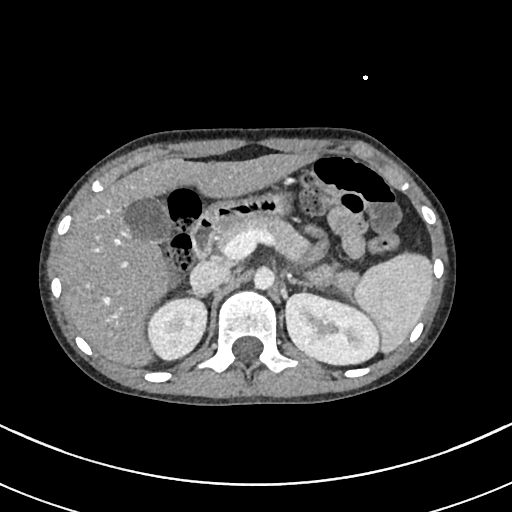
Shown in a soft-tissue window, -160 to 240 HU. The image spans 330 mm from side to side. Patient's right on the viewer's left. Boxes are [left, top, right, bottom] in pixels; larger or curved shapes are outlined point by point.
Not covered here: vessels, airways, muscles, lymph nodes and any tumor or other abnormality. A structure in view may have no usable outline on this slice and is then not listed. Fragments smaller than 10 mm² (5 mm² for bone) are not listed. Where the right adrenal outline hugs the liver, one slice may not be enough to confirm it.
CT, axial slice, 5-year-old male, with contrast.
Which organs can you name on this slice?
Vertebral canal, liver, gallbladder, spleen, stomach, pancreas, duodenum, small bowel, large bowel, right adrenal, left adrenal, right kidney and left kidney.
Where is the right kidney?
Outline 179,298 194,298 204,305 206,310 205,329 199,341 190,351 173,359 165,359 160,357 153,349 148,336 148,325 152,315 161,306.
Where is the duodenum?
Outline 202,216 208,217 216,225 217,228 212,236 211,248 208,254 200,259 196,255 192,239 192,230.
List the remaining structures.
- Vertebral canal: outline 245,336 256,338 260,341 262,345 261,353 252,359 239,358 233,353 232,350 234,342 238,338
- Liver: outline 302,154 318,156 257,189 233,197 213,198 195,184 182,183 160,193 130,198 121,209 124,227 138,240 157,245 177,277 175,285 149,308 144,319 143,333 152,357 142,365 121,363 105,356 81,334 66,306 58,261 72,220 88,200 122,178 161,160 238,162 266,155
- Gallbladder: outline 139,196 150,196 163,206 169,221 169,234 164,240 150,242 137,237 127,228 123,218 124,208 130,200
- Spleen: outline 404,253 422,254 429,260 432,269 431,288 419,317 407,335 393,349 383,352 380,330 357,303 355,289 369,268
- Stomach: outline 272,194 282,196 288,202 291,207 288,214 256,215 226,222 219,222 212,219 207,213 209,205 217,201
- Pancreas: outline 254,217 275,217 285,221 309,242 309,249 301,258 292,261 278,251 275,246 276,239 274,236 268,231 260,228 246,229 233,236 225,243 222,243 220,231 226,224; outline 334,262 338,264 335,270 336,272 348,269 359,275 355,282 353,293 351,296 348,296 343,293 335,285 327,285 323,287 317,286 310,281 304,274 314,268 325,264 330,265
- Small bowel: outline 307,224 318,226 327,233 329,247 322,258 311,265 303,267 299,264 299,262 311,250 318,240 317,237 310,236 303,230 302,228; outline 334,155 355,158 377,171 393,190 402,212 399,223 389,231 375,232 370,227 367,229 363,234 365,252 357,259 344,251 340,237 333,233 326,219 330,209 340,201 340,195 334,187 322,182 312,169 317,159
- Large bowel: outline 180,186 186,186 195,190 203,204 202,212 190,230 195,258 192,266 187,271 181,271 170,265 166,253 168,243 175,229 170,219 165,200 171,190; [284, 192, 295, 203]; outline 307,171 311,172 319,182 334,190 338,196 338,201 327,208 325,212 321,215 316,216 306,214 302,211 300,207 298,200 298,193 302,189 300,177 304,172; outline 385,233 397,234 399,242 396,249 387,251 382,255 370,252 367,248 368,241 375,236
- Right adrenal: [188, 291, 206, 297]
- Left adrenal: [289, 277, 312, 287]
- Left kidney: outline 296,293 318,295 349,305 364,314 377,330 378,346 375,353 359,363 334,364 320,361 302,351 292,341 285,317 286,302
- Bone: [51, 278, 61, 297]; [58, 216, 70, 234]; [76, 337, 91, 354]; [92, 181, 102, 191]; [145, 372, 170, 382]; outline 242,292 257,294 270,303 275,316 277,351 286,358 286,361 296,361 294,366 285,367 277,372 270,369 259,358 264,346 262,341 255,335 245,334 236,338 232,343 231,351 234,359 225,369 216,371 207,366 199,367 213,357 218,350 220,310 223,304 232,296; [345, 368, 368, 377]; [410, 323, 422, 341]; [421, 206, 435, 223]; [433, 259, 443, 277]
- Body surface (skin): outline 298,127 346,128 371,136 403,161 441,204 453,236 455,286 447,319 424,355 405,373 383,386 317,403 173,403 115,391 85,373 56,339 42,305 38,282 46,229 55,210 76,182 119,147 157,132 196,128